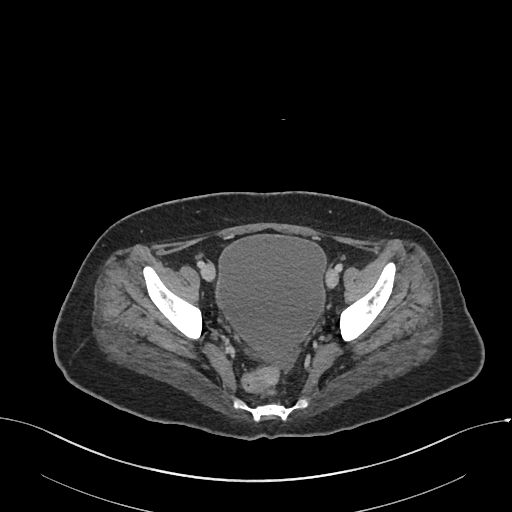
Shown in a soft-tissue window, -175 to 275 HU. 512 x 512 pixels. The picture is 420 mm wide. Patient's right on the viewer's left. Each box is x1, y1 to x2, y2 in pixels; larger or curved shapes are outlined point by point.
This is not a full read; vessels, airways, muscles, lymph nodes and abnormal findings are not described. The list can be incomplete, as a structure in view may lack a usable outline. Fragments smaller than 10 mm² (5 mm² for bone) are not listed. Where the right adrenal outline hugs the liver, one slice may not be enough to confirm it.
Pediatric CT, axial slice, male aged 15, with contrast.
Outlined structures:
The bladder is at outline [256, 234, 309, 240, 319, 245, 326, 257, 322, 276, 325, 289, 323, 309, 301, 342, 280, 355, 265, 354, 249, 345, 226, 320, 217, 298, 218, 261, 222, 251, 230, 243]. Rectum: x1=240 y1=365 x2=280 y2=396. Bone: outline [147, 266, 156, 273, 162, 283, 173, 294, 195, 306, 200, 311, 201, 331, 199, 337, 190, 338, 181, 332, 152, 301, 143, 274, 143, 270]; outline [301, 400, 306, 401, 306, 406, 295, 407, 286, 416, 285, 419, 276, 414, 263, 414, 259, 417, 258, 420, 256, 420, 249, 410, 241, 407, 236, 407, 234, 404, 235, 402, 237, 402, 240, 405, 245, 405, 251, 409, 255, 409, 259, 406, 269, 405, 278, 405, 287, 409, 292, 408]; outline [389, 263, 392, 263, 395, 266, 395, 273, 391, 293, 387, 301, 372, 322, 357, 337, 351, 340, 345, 340, 342, 337, 340, 329, 340, 316, 342, 312, 369, 292, 378, 280, 382, 270]. Body surface (skin): outline [291, 190, 319, 192, 370, 204, 415, 224, 433, 239, 455, 274, 483, 343, 483, 364, 470, 381, 398, 413, 350, 429, 316, 437, 259, 439, 236, 439, 187, 425, 151, 421, 109, 405, 68, 381, 54, 357, 54, 326, 84, 259, 109, 227, 133, 212, 180, 198, 216, 192, 282, 193].